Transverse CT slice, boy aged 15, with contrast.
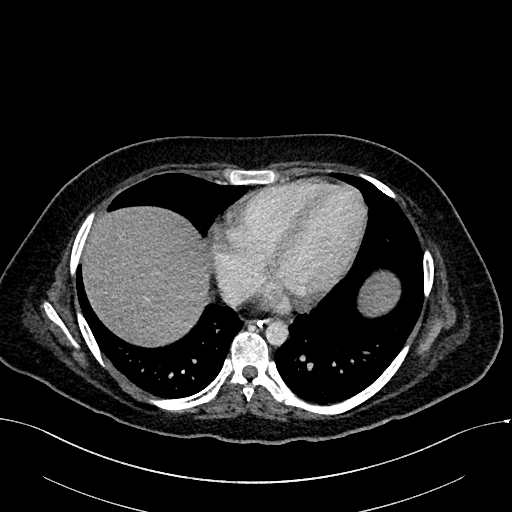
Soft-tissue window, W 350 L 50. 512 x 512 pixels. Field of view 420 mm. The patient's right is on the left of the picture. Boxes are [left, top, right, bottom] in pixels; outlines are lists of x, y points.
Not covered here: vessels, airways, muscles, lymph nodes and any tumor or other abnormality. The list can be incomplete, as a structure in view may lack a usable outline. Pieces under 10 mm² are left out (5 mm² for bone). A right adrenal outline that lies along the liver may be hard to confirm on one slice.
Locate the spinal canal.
Outline 248,365 255,367 257,371 255,376 243,376 243,368.
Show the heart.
Outline 316,175 329,176 353,186 365,201 365,226 349,269 317,303 291,318 252,307 241,311 230,308 218,294 209,252 208,243 217,218 252,190.
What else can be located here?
- Right lung: outline 78,278 98,320 113,335 137,348 151,350 178,342 199,322 210,305 230,308 242,325 226,340 227,352 221,367 202,389 190,395 153,389 118,368 98,344 80,305 with a hole 170,371 174,376 169,380 167,374; outline 163,174 186,174 220,186 244,186 246,191 218,213 204,233 200,232 187,217 168,207 125,205 115,209 110,208 112,201 125,190 153,176
- Liver: outline 138,206 163,208 187,220 201,236 208,262 208,293 198,318 181,337 157,346 132,343 114,333 95,312 83,280 84,251 95,224 105,214; outline 381,271 390,272 397,279 399,284 399,294 397,300 393,305 384,309 364,309 358,305 360,291 369,277
- Esophagus: outline 266,318 269,319 269,325 264,330 263,333 258,333 256,330 255,321 257,319
- Left lung: outline 341,174 369,182 388,196 405,215 421,249 423,301 401,348 367,386 339,400 320,401 294,391 280,374 274,355 289,341 290,326 294,321 309,316 349,274 362,248 370,208 356,186 338,177 with a hole 378,266 388,267 399,276 402,297 389,314 368,320 356,311 354,300 363,279 with a hole 361,349 370,353 364,355 360,352 with a hole 302,353 307,361 314,363 310,372 297,359
- Spleen: outline 358,307 365,311 381,311 388,310 390,308 391,309 387,313 377,317 368,317 364,315 358,309
- Skeleton: outline 47,304 50,305 54,310 76,345 72,342 63,329 49,317 44,306; outline 92,214 93,217 89,230 81,249 77,264 72,272 70,268 70,259 74,241 80,228 87,218; outline 78,314 84,319 95,340 99,350 99,355 102,362 101,363 91,351 82,334 78,323; outline 244,332 256,334 264,341 267,347 267,361 275,365 281,380 293,396 308,405 319,407 340,404 360,393 370,386 406,347 407,351 398,368 376,392 340,413 317,413 287,404 284,399 277,400 265,386 252,382 258,375 258,370 249,363 241,372 246,380 245,383 231,380 235,373 232,368 215,395 207,401 175,410 154,403 186,398 207,387 220,373 225,361 231,360 234,340; outline 267,170 270,170 273,173 273,179 270,182 266,183 235,183 230,178 230,174 233,171 253,172; [243, 387, 253, 400]; outline 363,176 368,176 382,183 393,193 393,196 385,193; outline 426,252 430,255 433,263 433,279 431,287 427,294 425,293 424,289 424,255
- Outer skin contour: outline 284,134 342,134 368,140 402,154 439,185 473,241 491,277 501,308 501,344 491,366 478,381 430,407 370,429 324,441 302,440 267,445 230,443 209,437 182,439 149,433 95,413 59,395 37,379 0,362 1,272 44,209 69,180 99,158 145,140 168,136 260,137